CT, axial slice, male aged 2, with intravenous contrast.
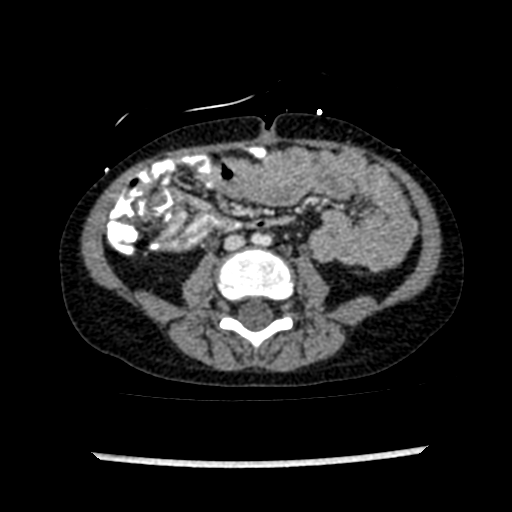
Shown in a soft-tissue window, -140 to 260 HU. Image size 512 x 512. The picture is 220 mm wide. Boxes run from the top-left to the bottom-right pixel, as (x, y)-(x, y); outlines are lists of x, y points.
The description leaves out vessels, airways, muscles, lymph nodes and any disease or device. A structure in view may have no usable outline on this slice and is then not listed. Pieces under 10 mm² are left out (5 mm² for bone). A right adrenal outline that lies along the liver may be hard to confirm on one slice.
Structures:
| Organ or tissue | Where |
|---|---|
| Small intestine | outline (171, 185) (211, 203) (224, 216) (241, 221) (243, 226) (226, 233) (221, 233) (214, 228) (196, 247) (189, 251) (156, 252) (160, 244) (154, 241) (154, 238) (173, 219) (175, 198) (169, 187); outline (293, 146) (336, 153) (348, 148) (364, 154) (370, 166) (381, 165) (394, 177) (405, 195) (412, 218) (418, 224) (417, 235) (401, 262) (382, 271) (371, 271) (362, 263) (349, 265) (335, 257) (321, 262) (312, 255) (308, 238) (322, 225) (321, 213) (328, 209) (338, 210) (354, 220) (361, 220) (376, 210) (365, 193) (336, 200) (309, 191) (294, 204) (284, 206) (250, 197) (231, 199) (194, 176) (211, 175) (216, 161) (222, 157) (243, 156) (257, 164) (272, 149) |
| Large intestine | outline (194, 153) (207, 153) (214, 157) (211, 173) (197, 173) (187, 165) (178, 167) (168, 185) (174, 201) (171, 206) (171, 219) (168, 222) (159, 220) (144, 231) (142, 238) (133, 244) (135, 249) (131, 255) (115, 249) (106, 237) (105, 221) (127, 180) (141, 167) (159, 158); (148, 243)-(159, 249); (244, 147)-(267, 159); (244, 216)-(296, 228) |
| Skeleton | outline (247, 250) (268, 252) (282, 261) (289, 272) (289, 280) (292, 284) (291, 293) (288, 296) (276, 299) (266, 295) (243, 295) (230, 299) (222, 293) (218, 285) (223, 265) (236, 254); outline (225, 317) (237, 320) (246, 329) (252, 332) (258, 332) (266, 328) (272, 322) (285, 317) (289, 317) (291, 319) (292, 325) (288, 329) (278, 330) (274, 332) (257, 346) (255, 346) (248, 339) (233, 329) (224, 329) (220, 327) (220, 322) |
| Outer skin contour | outline (298, 112) (331, 116) (365, 130) (404, 154) (438, 187) (455, 218) (464, 260) (459, 299) (443, 326) (415, 351) (383, 371) (348, 381) (295, 388) (217, 388) (178, 383) (142, 372) (88, 343) (68, 315) (59, 271) (62, 233) (73, 209) (87, 190) (120, 160) (185, 124) (226, 115) (270, 118) |